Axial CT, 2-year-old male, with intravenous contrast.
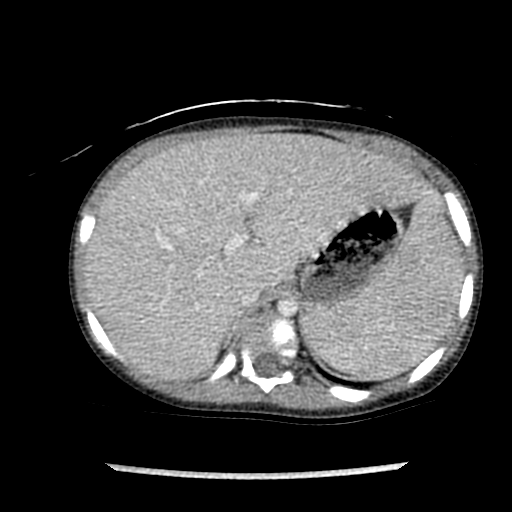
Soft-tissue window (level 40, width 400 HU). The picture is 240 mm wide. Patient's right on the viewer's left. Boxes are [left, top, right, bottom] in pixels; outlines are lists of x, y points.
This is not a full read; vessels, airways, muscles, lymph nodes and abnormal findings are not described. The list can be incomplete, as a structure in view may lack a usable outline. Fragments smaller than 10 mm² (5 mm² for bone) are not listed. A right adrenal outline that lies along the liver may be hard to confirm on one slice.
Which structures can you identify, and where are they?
Liver: outline 261,134 317,136 368,150 413,172 435,193 397,206 362,207 342,217 286,276 231,322 211,367 205,373 186,379 145,373 126,357 107,333 88,293 86,252 102,205 123,176 162,150 200,140
Right adrenal gland: [222, 330, 233, 348]
Spinal canal: outline 263,351 275,352 279,354 283,359 283,367 278,374 273,376 265,376 260,374 256,370 254,360 256,356
Spleen: outline 426,197 436,203 451,226 463,259 461,288 449,325 421,360 401,371 382,376 360,376 336,369 325,362 306,339 302,315 308,310 339,311 374,285 397,253 415,205
Stomach: outline 376,207 393,212 403,228 397,248 386,267 366,289 341,307 321,308 309,303 301,290 301,275 310,253 342,222
Bones: [80, 216, 94, 242]; outline 89,312 94,316 101,326 109,342 112,345 113,350 115,352 114,354 107,350 97,340 88,320; [214, 354, 235, 378]; outline 244,355 246,355 251,361 251,366 254,371 254,374 257,377 266,379 273,377 281,378 284,373 289,372 292,377 291,381 285,383 277,383 269,391 266,392 257,383 242,374 244,367; [274, 320, 294, 343]; [283, 348, 295, 357]; [331, 387, 368, 402]; [410, 348, 443, 382]; outline 447,193 453,194 464,212 470,231 470,238 468,244 466,244 461,238 452,219 445,196; [459, 276, 472, 317]
Skin surface: outline 230,114 323,118 372,126 415,143 455,175 467,195 477,223 483,278 470,339 452,371 438,386 399,405 333,419 195,411 171,406 141,393 118,378 97,357 78,324 68,281 71,233 84,197 101,171 138,140 189,120